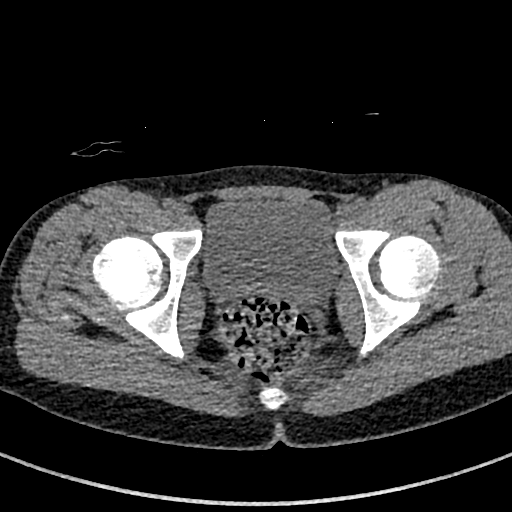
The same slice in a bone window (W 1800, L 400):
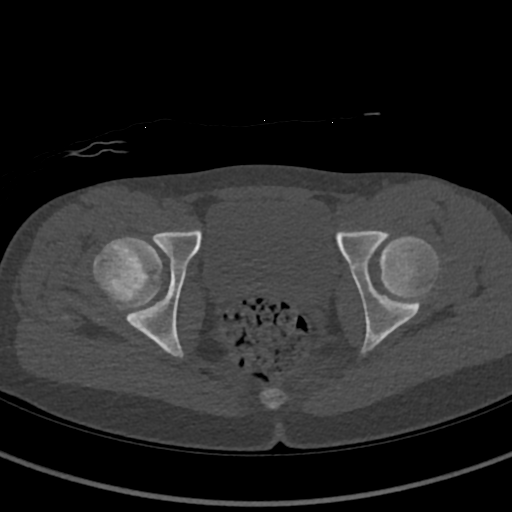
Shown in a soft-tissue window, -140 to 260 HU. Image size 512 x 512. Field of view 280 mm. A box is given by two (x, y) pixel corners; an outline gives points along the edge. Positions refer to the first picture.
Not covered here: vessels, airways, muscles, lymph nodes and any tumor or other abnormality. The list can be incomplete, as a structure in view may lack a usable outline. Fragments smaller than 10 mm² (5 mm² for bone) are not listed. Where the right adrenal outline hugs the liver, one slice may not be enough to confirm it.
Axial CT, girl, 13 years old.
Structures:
Right proximal femur: (50, 300)-(74, 324); outline (121, 236) (136, 238) (149, 244) (162, 264) (162, 279) (157, 293) (145, 305) (131, 310) (112, 304) (102, 294) (91, 273) (91, 263) (99, 248) (107, 241). The urinary bladder is at outline (290, 199) (315, 200) (329, 213) (338, 266) (333, 285) (328, 289) (318, 289) (282, 276) (255, 276) (221, 285) (207, 285) (203, 279) (206, 207) (232, 200). The rectum is at outline (257, 292) (291, 298) (312, 316) (317, 327) (314, 347) (304, 364) (281, 381) (259, 386) (244, 380) (229, 365) (215, 319) (216, 305) (222, 300). The left proximal femur is at outline (402, 235) (411, 235) (427, 240) (433, 246) (438, 257) (438, 271) (433, 287) (423, 295) (413, 298) (399, 297) (388, 291) (382, 283) (379, 273) (380, 251) (390, 240). Other bones: outline (196, 229) (201, 232) (200, 246) (187, 263) (177, 302) (176, 328) (183, 352) (183, 355) (179, 357) (162, 349) (131, 325) (126, 316) (134, 310) (158, 302) (168, 290) (170, 259) (153, 241) (154, 234); (259, 388)-(285, 408); outline (361, 230) (380, 230) (388, 233) (367, 264) (373, 287) (380, 294) (393, 300) (415, 298) (419, 302) (419, 308) (411, 318) (365, 353) (361, 352) (366, 333) (362, 299) (349, 265) (336, 242) (336, 233) (339, 231). The skin surface is at outline (243, 165) (293, 166) (350, 174) (421, 174) (483, 194) (510, 210) (510, 397) (441, 423) (370, 441) (332, 447) (227, 451) (168, 445) (109, 433) (52, 415) (1, 393) (1, 253) (34, 212) (60, 196) (113, 180) (187, 174).